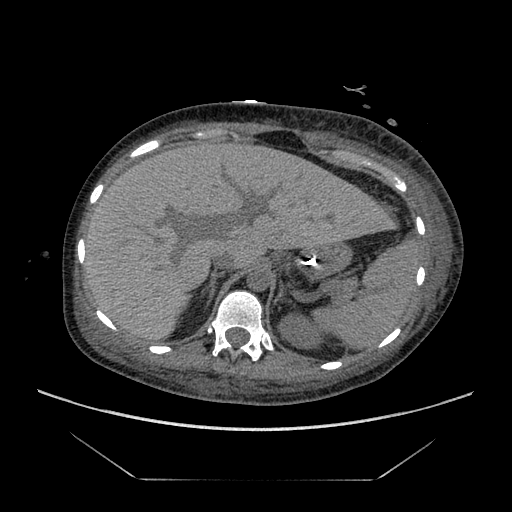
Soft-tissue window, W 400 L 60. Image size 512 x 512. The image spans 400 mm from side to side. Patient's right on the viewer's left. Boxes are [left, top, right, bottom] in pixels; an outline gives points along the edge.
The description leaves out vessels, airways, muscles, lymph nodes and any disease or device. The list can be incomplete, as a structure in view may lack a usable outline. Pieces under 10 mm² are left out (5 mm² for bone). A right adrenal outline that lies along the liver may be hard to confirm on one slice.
Transverse CT slice, 15-year-old female.
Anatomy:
Liver: outline 217,143 264,146 315,164 374,200 396,226 332,242 289,248 269,247 240,267 236,267 231,253 218,253 210,259 204,279 185,292 189,299 173,329 158,339 136,335 103,311 88,281 86,246 94,211 110,186 140,162 177,148
Right adrenal gland: outline 212,271 216,271 217,273 215,288 212,298 205,307 209,292 208,291 202,297 200,296 200,294 207,284
Spinal canal: [225, 328, 249, 346]
Left adrenal gland: outline 279,279 281,279 282,281 285,294 292,301 278,302 275,308 272,308 272,303 279,292
Left kidney: [279, 312, 323, 349]
Stomach: [295, 241, 352, 282]
Spleen: outline 411,239 416,243 416,266 409,298 401,314 379,339 367,346 355,347 314,317 313,313 317,309 342,308 369,295 372,292 363,280 365,272 388,248
Pancreas: [319, 276, 358, 305]
Bones: [78, 241, 84, 261]; [90, 185, 102, 201]; [97, 311, 113, 328]; outline 152,141 155,141 157,143 157,145 154,148 138,155 132,154 139,147; [150, 346, 169, 353]; outline 233,292 246,292 252,295 259,303 261,309 259,320 262,328 269,336 271,348 269,349 264,342 261,342 259,345 261,352 256,359 242,349 242,346 249,341 250,334 244,327 237,325 228,328 224,333 229,345 216,354 213,353 215,331 212,323 218,315 218,310 223,300; [323, 362, 340, 369]; [381, 329, 399, 345]; [396, 181, 405, 190]; [416, 218, 423, 233]; [416, 268, 424, 283]
Skin surface: outline 239,100 334,110 389,124 425,159 453,205 463,242 461,272 453,296 425,338 395,367 367,385 326,399 293,405 203,401 149,387 99,365 78,348 68,332 62,299 62,250 72,208 92,170 118,141 158,116 200,104